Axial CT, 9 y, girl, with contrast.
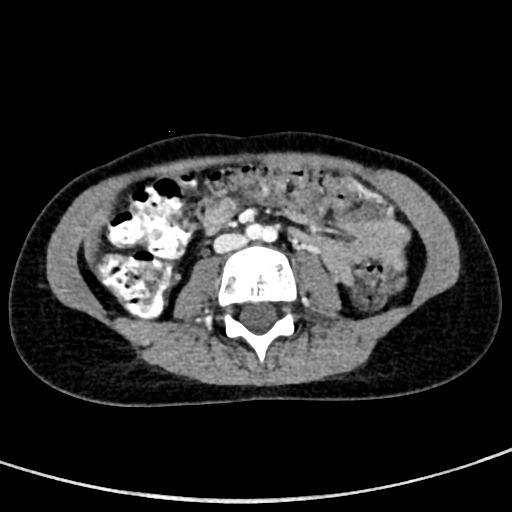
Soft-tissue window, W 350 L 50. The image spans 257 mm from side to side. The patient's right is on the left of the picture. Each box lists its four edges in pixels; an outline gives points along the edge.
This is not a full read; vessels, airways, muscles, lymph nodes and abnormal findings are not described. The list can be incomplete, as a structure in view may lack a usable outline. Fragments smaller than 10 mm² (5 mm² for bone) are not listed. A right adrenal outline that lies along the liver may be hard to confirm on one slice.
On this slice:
- Liver: outline (108, 201) (112, 201) (113, 204) (101, 229) (100, 240) (95, 261) (93, 265) (90, 266) (85, 256) (84, 237) (94, 216) (98, 210)
- Large intestine: outline (246, 163) (321, 168) (344, 174) (386, 199) (393, 207) (394, 215) (375, 220) (344, 221) (331, 217) (317, 221) (299, 208) (244, 203) (232, 193) (227, 193) (209, 207) (200, 230) (188, 244) (183, 257) (173, 264) (169, 283) (162, 294) (164, 305) (161, 313) (151, 319) (131, 314) (94, 273) (99, 257) (117, 250) (106, 235) (106, 221) (127, 205) (138, 181) (173, 172) (207, 173); left=348, top=258, right=407, bottom=312
- Small intestine: outline (228, 194) (231, 194) (242, 204) (245, 205) (245, 208) (229, 219) (217, 233) (210, 236) (207, 235) (204, 232) (203, 225) (210, 208) (217, 200); outline (283, 209) (301, 210) (319, 223) (331, 218) (341, 222) (379, 221) (390, 218) (399, 220) (411, 231) (411, 239) (405, 249) (407, 267) (400, 270) (382, 259) (366, 258) (351, 267) (355, 280) (353, 285) (348, 287) (328, 271) (321, 257) (321, 250) (293, 235) (288, 226) (294, 226) (315, 236) (342, 240) (350, 240) (351, 234) (334, 226) (320, 227) (299, 223) (288, 218) (282, 212)
- Bones: outline (253, 246) (272, 249) (285, 256) (295, 282) (296, 293) (292, 300) (254, 301) (250, 299) (225, 305) (220, 303) (218, 295) (226, 262) (235, 253); outline (227, 315) (233, 320) (240, 323) (248, 331) (255, 335) (263, 335) (267, 333) (276, 322) (283, 319) (287, 315) (290, 315) (292, 317) (293, 331) (289, 335) (280, 334) (273, 338) (267, 345) (263, 359) (261, 360) (254, 347) (243, 336) (237, 335) (230, 337) (226, 333) (225, 317)
- Skin surface: outline (279, 130) (330, 134) (403, 156) (430, 171) (464, 205) (491, 252) (501, 289) (497, 331) (486, 352) (472, 367) (437, 387) (380, 399) (279, 399) (124, 407) (95, 403) (63, 393) (43, 382) (25, 365) (10, 333) (10, 283) (18, 254) (32, 224) (62, 187) (91, 168) (170, 136) (196, 132) (254, 134)